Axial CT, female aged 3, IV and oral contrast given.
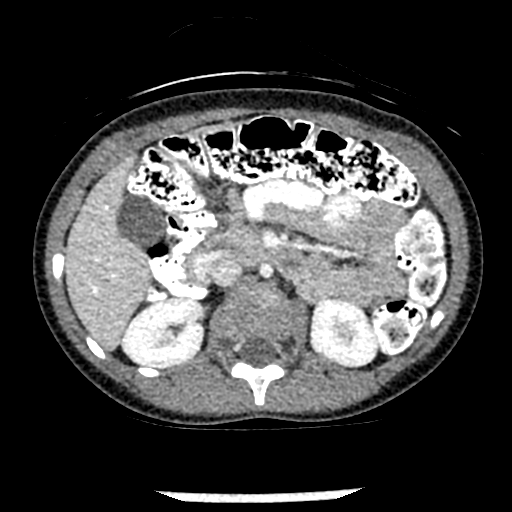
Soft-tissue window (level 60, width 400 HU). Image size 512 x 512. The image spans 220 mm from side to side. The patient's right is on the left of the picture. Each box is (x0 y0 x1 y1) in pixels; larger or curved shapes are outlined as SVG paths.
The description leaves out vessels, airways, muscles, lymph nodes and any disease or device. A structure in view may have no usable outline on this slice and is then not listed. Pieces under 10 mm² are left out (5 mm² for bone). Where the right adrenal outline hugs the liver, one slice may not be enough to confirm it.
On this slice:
Liver at outline M134 153L136 156L113 208L111 222L120 238L145 255L150 279L116 346L107 351L86 330L70 301L65 271L66 248L72 225L91 188L108 170Z; (190 122 230 132); 18.1 cm². Gallbladder: outline M132 195L143 196L151 200L161 214L163 232L154 244H139L125 239L117 232L114 226V213L118 204L122 199Z; 3.7 cm². Pancreas: outline M244 225L254 226L263 244L258 247L226 246L222 239L223 233L232 227Z; 1.4 cm². Duodenum at outline M208 241L219 242L228 249L289 247L305 259L306 269L300 278L290 280L282 276L266 261L253 269H245L237 261L226 259L220 262L213 271V281L202 284L190 275L188 259L195 248Z; 5.3 cm². Small intestine: outline M269 179L298 180L313 185L327 196L345 192L361 202L376 198L405 209L409 216L394 232L393 238L394 262L407 281L405 293L382 301L370 312L345 299L323 298L309 304L298 296L293 290V283L305 275L308 253L323 256L338 265L358 264L367 257L336 243L274 225L251 220L227 225V187L244 188Z; 23.9 cm². The large intestine is at outline M261 114L304 119L381 144L419 182L421 192L417 203L413 207H404L374 196L362 201L343 190L325 194L311 182L285 177L248 185L203 177L198 184L220 230L189 252L185 268L195 283L211 287L209 293L202 300L176 295L144 304L142 302L151 283V268L144 250L162 238L165 219L160 207L150 197L127 190V177L135 161L145 149L165 136L214 130Z; outline M420 207L432 211L443 229L447 280L436 302L425 309V324L413 342L396 355H386L380 350V339L371 314L385 301L406 295L408 279L395 261V236Z; 51.6 cm². Right kidney at outline M173 297H190L200 304L203 313L199 321L204 330L201 347L196 355L177 365L164 368L142 367L124 353L121 348L122 337L132 319L141 310L150 304Z; 8.6 cm². Left kidney at outline M325 299H336L353 304L367 316L378 340L377 353L370 362L358 367H347L322 355L310 346V326L314 308L319 301Z; 6.8 cm². The bones are at (52 254 64 278); (86 337 105 358); (138 367 158 377); outline M239 362L245 363L253 368H263L267 365L275 364L284 371L281 377L273 379L268 384L264 394V402L261 405L256 404L254 400L253 390L249 383L245 379L234 377L231 374L232 368Z; (430 311 443 327). The skin surface is at outline M243 86H293L334 91L409 118L448 157L475 206L482 240V275L477 301L465 329L446 357L423 379L390 401L359 415L321 422L254 420L197 427L175 425L142 415L106 395L74 365L52 334L40 308L33 276L36 225L52 186L84 143L111 119L145 102L194 90Z.